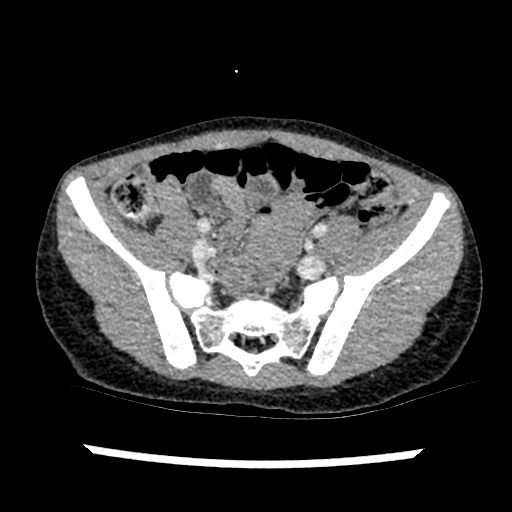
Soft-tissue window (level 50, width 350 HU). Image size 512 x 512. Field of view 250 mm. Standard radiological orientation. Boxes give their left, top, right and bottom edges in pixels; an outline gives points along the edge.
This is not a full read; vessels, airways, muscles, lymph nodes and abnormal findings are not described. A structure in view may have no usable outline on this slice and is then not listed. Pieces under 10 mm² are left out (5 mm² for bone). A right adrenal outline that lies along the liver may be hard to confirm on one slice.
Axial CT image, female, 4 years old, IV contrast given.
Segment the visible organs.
- Small bowel: outline (267, 140) (336, 159) (340, 180) (349, 185) (356, 204) (351, 210) (332, 213) (314, 222) (305, 233) (297, 261) (273, 286) (252, 294) (233, 294) (216, 281) (208, 266) (216, 255) (216, 249) (207, 241) (211, 227) (208, 217) (200, 213) (161, 215) (155, 189) (140, 165) (175, 150) (239, 147)
- Large bowel: outline (135, 169) (139, 170) (145, 176) (155, 195) (157, 214) (154, 220) (148, 224) (137, 224) (128, 221) (120, 214) (110, 199) (110, 188) (113, 183) (124, 174); outline (342, 159) (371, 162) (391, 178) (399, 201) (399, 211) (391, 220) (374, 228) (365, 227) (359, 222) (356, 217) (356, 194) (351, 185) (342, 180) (340, 164)
- Bone: outline (79, 177) (84, 179) (90, 197) (110, 233) (138, 261) (150, 269) (165, 273) (165, 288) (171, 302) (179, 310) (195, 354) (195, 362) (191, 365) (179, 368) (169, 362) (137, 272) (82, 221) (66, 191) (70, 183); outline (176, 272) (204, 280) (208, 289) (202, 305) (214, 312) (224, 311) (247, 299) (261, 300) (292, 314) (304, 304) (304, 290) (309, 285) (334, 276) (338, 288) (329, 309) (317, 316) (319, 321) (300, 356) (280, 356) (277, 361) (265, 363) (254, 375) (249, 375) (238, 361) (221, 352) (206, 351) (200, 344) (191, 319) (199, 308) (185, 308) (174, 297) (169, 280) with a hole (233, 331) (248, 335) (274, 332) (280, 339) (273, 348) (250, 354) (227, 338); outline (436, 192) (442, 193) (450, 203) (430, 237) (408, 260) (373, 286) (332, 367) (323, 374) (313, 374) (308, 365) (327, 319) (343, 291) (344, 276) (362, 275) (390, 256) (412, 232)
- Body surface (skin): outline (232, 116) (301, 119) (331, 126) (428, 170) (454, 190) (477, 244) (482, 289) (479, 313) (471, 336) (455, 364) (442, 378) (373, 407) (343, 413) (303, 415) (243, 406) (193, 405) (147, 399) (92, 384) (74, 370) (46, 324) (35, 282) (38, 242) (58, 182) (72, 166) (96, 154) (198, 122)